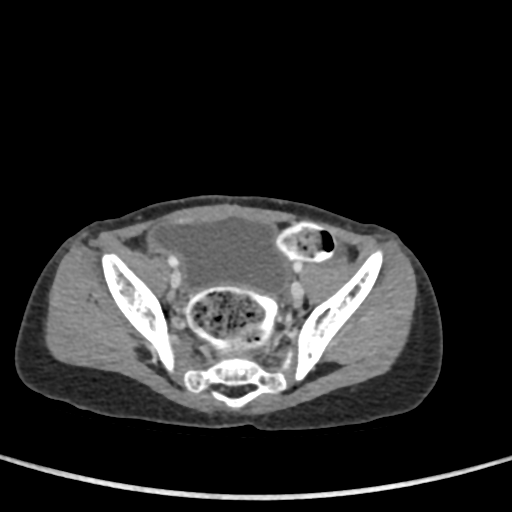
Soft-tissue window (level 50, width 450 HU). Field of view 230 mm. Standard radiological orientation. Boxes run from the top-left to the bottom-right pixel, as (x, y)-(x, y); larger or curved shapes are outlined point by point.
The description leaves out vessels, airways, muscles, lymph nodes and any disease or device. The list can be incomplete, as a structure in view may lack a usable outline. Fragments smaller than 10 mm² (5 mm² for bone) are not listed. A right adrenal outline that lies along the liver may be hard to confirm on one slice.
Pediatric CT, axial slice, male aged 2, with contrast.
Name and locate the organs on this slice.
[{"structure": "urinary bladder", "location": ["outline (233, 214) (265, 220) (276, 227) (277, 248) (286, 256) (291, 268) (286, 300) (280, 302) (244, 285) (216, 284) (194, 292) (187, 291) (183, 288) (183, 269) (179, 258) (154, 248) (146, 237) (154, 225) (162, 222) (207, 220)"]},
{"structure": "large intestine", "location": ["outline (213, 286) (242, 286) (271, 298) (278, 306) (273, 326) (246, 329) (225, 350) (210, 344) (189, 324) (186, 309) (192, 297)", "outline (301, 220) (315, 222) (327, 229) (337, 240) (346, 246) (348, 249) (347, 259) (341, 262) (312, 262) (290, 258) (278, 247) (278, 236) (282, 230)"]},
{"structure": "rectum", "location": ["outline (256, 328) (269, 328) (272, 330) (272, 335) (270, 339) (264, 345) (251, 350) (235, 351) (232, 349) (232, 346) (235, 341) (240, 336) (249, 330)"]},
{"structure": "bones", "location": ["outline (108, 254) (113, 254) (119, 258) (158, 301) (173, 356) (171, 368) (164, 364) (151, 342) (136, 329) (116, 303) (106, 281) (102, 264) (104, 256)", "outline (231, 359) (247, 360) (269, 374) (280, 374) (285, 381) (285, 385) (281, 389) (261, 393) (242, 405) (232, 406) (222, 399) (217, 398) (215, 395) (219, 394) (233, 400) (238, 399) (255, 391) (257, 386) (251, 382) (224, 383) (207, 381) (201, 388) (192, 390) (188, 389) (184, 384) (184, 378) (188, 372) (202, 373) (224, 360)", "outline (376, 252) (381, 255) (381, 264) (369, 292) (334, 334) (317, 361) (304, 376) (298, 378) (296, 376) (298, 338) (305, 322) (319, 305) (346, 284) (366, 260)"]},
{"structure": "skin surface", "location": ["outline (208, 194) (268, 196) (302, 202) (382, 227) (398, 237) (424, 269) (441, 318) (441, 365) (427, 395) (405, 412) (366, 423) (323, 429) (267, 431) (192, 428) (116, 418) (51, 399) (28, 386) (16, 366) (16, 340) (32, 289) (55, 252) (71, 236) (95, 222) (157, 202)"]}]